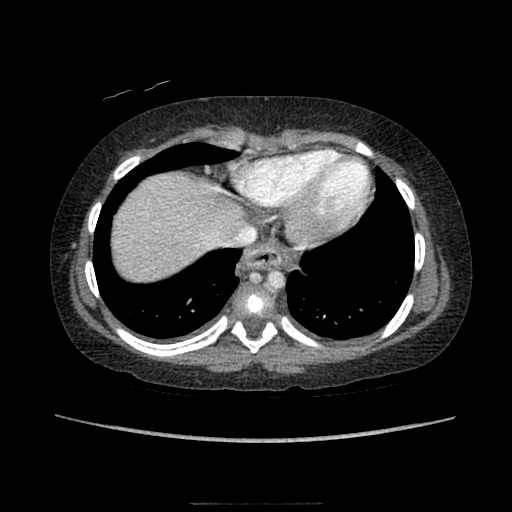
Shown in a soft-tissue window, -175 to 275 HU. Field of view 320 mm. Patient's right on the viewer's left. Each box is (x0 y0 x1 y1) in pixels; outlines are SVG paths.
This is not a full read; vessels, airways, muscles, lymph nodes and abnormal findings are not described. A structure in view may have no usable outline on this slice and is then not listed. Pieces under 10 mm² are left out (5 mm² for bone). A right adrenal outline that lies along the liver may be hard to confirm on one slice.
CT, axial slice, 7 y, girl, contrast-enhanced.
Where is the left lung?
Outline M378 169L394 184L409 213L413 232L411 281L397 310L378 329L345 339L319 335L291 314L286 282L292 272L302 269L300 261L304 254L338 238L361 220L374 200Z.
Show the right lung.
Outline M191 142L233 150L237 154L226 161L186 165L142 178L125 195L111 218V265L125 282L154 284L178 274L214 250L236 248L240 254L233 273L238 282L220 310L200 326L183 335L152 337L128 327L105 303L94 269V233L102 206L119 180L163 150Z.
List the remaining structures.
Spinal canal: outline M250 318H260L263 320V328L260 333L256 335H251L247 332L244 323L247 319Z
Heart: outline M308 146H333L357 153L371 166L374 185L369 205L353 225L324 243L296 248L246 202L230 183L229 174L236 166L255 158Z
Esophagus: outline M263 248H272L278 251L282 258L281 262L275 265L264 267L249 266L246 263L247 255L253 251Z
Liver: outline M172 171L202 178L233 197L245 212V231L235 241L206 252L167 277L143 283L129 281L118 273L112 259V224L125 199L141 182L156 174Z
Bones: outline M88 262L91 263L93 268L95 282L97 285V295H95L90 289L85 276V266Z; (88 203 100 231); outline M135 156L139 158L137 164L122 176L115 178L114 173L118 167L126 160Z; outline M224 316L227 320L226 326L214 341L200 348L177 353L172 356H157L143 352L130 345L118 333L119 330H123L140 340L152 344H173L188 340L203 333Z; outline M238 322L242 325L245 330V337L250 341L259 340L263 336L262 332L268 323H271L273 325L276 332L266 342L260 345L257 351L252 352L250 348L244 344L236 334L232 332L234 326Z; (247 295 263 312); outline M284 317L296 330L309 338L314 343V345H308L291 336L285 331L281 323L282 318Z; (356 142 371 155); outline M409 295L412 297V304L407 315L394 331L389 335L383 336L386 327L397 313L404 300Z; outline M397 180H400L410 189L414 197V205L412 208L407 204L401 194L396 184Z; outline M416 234H419L423 238L425 244L423 263L418 269L415 265Z
Skin surface: outline M208 96H313L339 100L389 118L427 147L444 169L459 200L472 261L471 292L465 316L441 353L410 371L331 389L196 391L153 385L108 369L90 360L74 345L58 315L50 280L52 227L72 176L88 153L108 133L130 118L164 104Z